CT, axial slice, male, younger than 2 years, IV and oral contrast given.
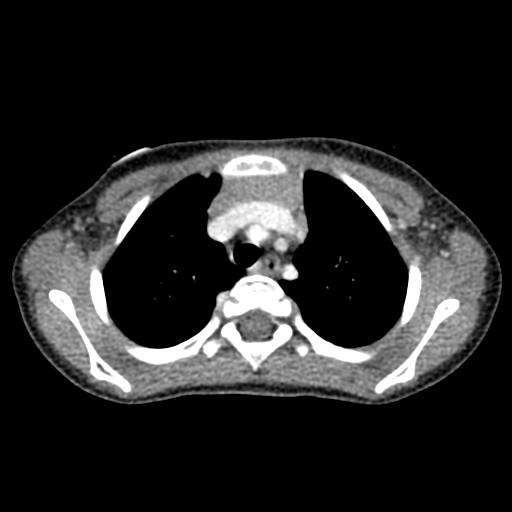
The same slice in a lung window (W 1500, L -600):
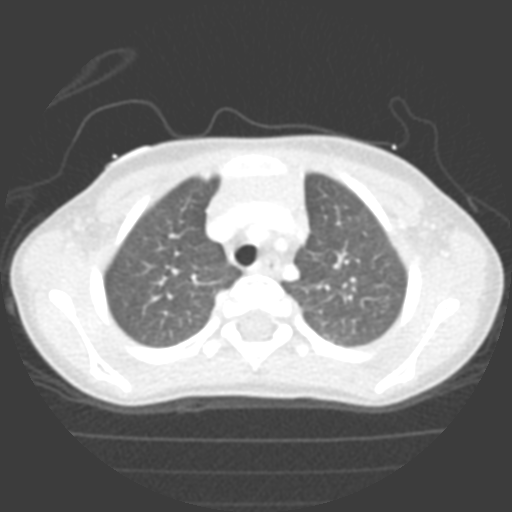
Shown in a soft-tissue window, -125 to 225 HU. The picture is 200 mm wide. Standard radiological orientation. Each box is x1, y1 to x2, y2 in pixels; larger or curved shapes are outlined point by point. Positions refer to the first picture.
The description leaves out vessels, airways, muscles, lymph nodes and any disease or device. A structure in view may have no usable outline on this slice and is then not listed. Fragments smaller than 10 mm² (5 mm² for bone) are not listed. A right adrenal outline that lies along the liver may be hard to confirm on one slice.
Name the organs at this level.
Right lung, thymus, spinal canal, esophagus and left lung.
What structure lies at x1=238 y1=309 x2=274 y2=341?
Spinal canal.
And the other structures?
Right lung: outline [213, 175, 217, 175, 220, 181, 205, 210, 205, 233, 223, 247, 232, 263, 234, 251, 243, 244, 253, 245, 258, 251, 257, 257, 242, 269, 242, 274, 230, 287, 216, 294, 209, 318, 196, 333, 166, 347, 139, 343, 117, 325, 110, 313, 104, 272, 136, 222, 157, 200, 191, 176, 208, 179]; about 23.4 cm² on this slice
Thymus: outline [288, 174, 299, 177, 307, 230, 286, 206, 271, 199, 243, 199, 216, 216, 212, 218, 209, 216, 210, 204, 224, 181, 246, 176]; about 4.1 cm² on this slice
Esophagus: x1=259 y1=253 x2=279 y2=274
Left lung: outline [309, 172, 324, 174, 340, 182, 362, 201, 382, 227, 406, 271, 405, 295, 397, 318, 381, 336, 362, 345, 340, 345, 318, 334, 305, 321, 302, 309, 286, 291, 286, 284, 299, 277, 294, 256, 310, 231, 304, 202, 304, 179]; about 21.4 cm² on this slice
Skeleton: outline [52, 290, 62, 291, 69, 296, 79, 324, 95, 352, 105, 363, 127, 381, 130, 386, 130, 389, 128, 391, 123, 390, 115, 383, 104, 379, 98, 379, 91, 373, 90, 356, 82, 336, 73, 322, 49, 298, 49, 293]; x1=90 y1=269 x2=107 y2=322; outline [145, 197, 147, 197, 148, 200, 144, 208, 124, 236, 117, 242, 117, 237, 120, 228, 126, 219, 127, 215, 132, 208]; outline [214, 318, 217, 318, 218, 320, 217, 326, 194, 354, 181, 357, 166, 363, 155, 364, 139, 359, 129, 351, 129, 349, 131, 348, 165, 349, 176, 346, 198, 334]; x1=203 y1=341 x2=219 y2=356; outline [230, 322, 233, 323, 235, 329, 240, 336, 240, 339, 243, 342, 247, 343, 268, 342, 272, 340, 274, 333, 282, 324, 289, 326, 291, 329, 291, 335, 288, 339, 262, 359, 255, 368, 232, 342, 221, 334, 222, 328]; x1=223 y1=155 x2=285 y2=175; x1=223 y1=274 x2=290 y2=316; outline [297, 316, 299, 316, 301, 321, 309, 329, 326, 342, 340, 348, 367, 354, 369, 357, 361, 361, 351, 362, 317, 353, 308, 338, 298, 329, 295, 323]; x1=296 y1=344 x2=308 y2=356; outline [343, 175, 348, 176, 361, 186, 365, 187, 374, 197, 388, 220, 390, 225, 389, 229, 385, 227, 360, 195, 345, 181, 342, 176]; outline [447, 299, 456, 299, 459, 303, 458, 307, 453, 313, 447, 316, 437, 325, 433, 333, 420, 350, 415, 359, 413, 376, 406, 381, 391, 384, 382, 391, 377, 392, 375, 390, 376, 386, 383, 379, 396, 370, 411, 355, 427, 331, 437, 307, 444, 300]; x1=402 y1=266 x2=421 y2=323
Outer skin contour: outline [292, 136, 352, 140, 399, 158, 457, 205, 482, 232, 499, 264, 500, 295, 487, 332, 457, 369, 422, 391, 382, 404, 251, 395, 197, 395, 150, 403, 120, 403, 84, 391, 50, 364, 24, 325, 12, 279, 20, 248, 41, 224, 114, 162, 136, 150, 193, 139]